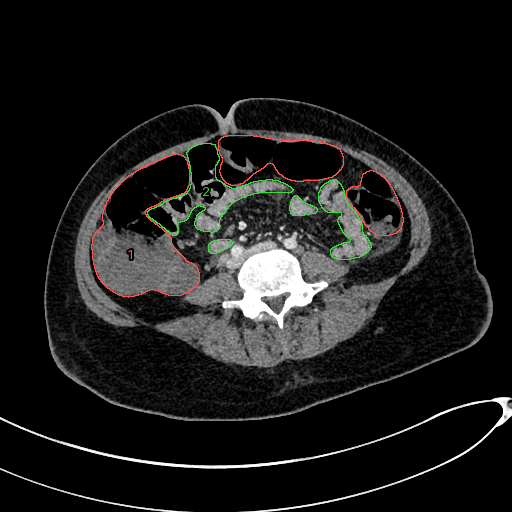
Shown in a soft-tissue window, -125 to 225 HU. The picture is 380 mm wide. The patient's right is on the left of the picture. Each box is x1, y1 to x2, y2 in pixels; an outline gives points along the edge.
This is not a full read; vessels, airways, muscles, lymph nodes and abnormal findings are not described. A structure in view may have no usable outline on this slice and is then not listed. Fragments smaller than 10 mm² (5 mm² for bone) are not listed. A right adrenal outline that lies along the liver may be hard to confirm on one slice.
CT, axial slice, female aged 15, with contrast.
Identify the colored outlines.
1: large intestine
2: small intestine
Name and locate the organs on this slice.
| Organ or tissue | Where |
|---|---|
| Small intestine | outline [201, 143, 215, 144, 219, 156, 215, 176, 226, 185, 235, 188, 253, 181, 272, 179, 287, 184, 293, 190, 288, 193, 259, 192, 234, 201, 220, 218, 219, 228, 213, 232, 195, 227, 196, 215, 205, 208, 199, 205, 191, 211, 186, 220, 178, 223, 178, 233, 172, 235, 150, 218, 147, 211, 187, 192, 191, 183, 191, 173, 186, 152, 192, 146]; outline [217, 239, 230, 239, 233, 243, 229, 247, 219, 252, 210, 253, 208, 251, 208, 244, 211, 241]; outline [294, 195, 297, 195, 304, 202, 316, 207, 317, 211, 315, 213, 304, 215, 292, 215, 289, 210, 289, 205]; outline [332, 179, 336, 179, 341, 184, 345, 198, 361, 221, 362, 231, 370, 242, 370, 249, 359, 257, 336, 259, 330, 254, 330, 249, 332, 247, 350, 240, 342, 232, 338, 224, 337, 219, 341, 213, 325, 211, 318, 201, 320, 187] |
| Large intestine | outline [175, 153, 187, 160, 189, 185, 184, 193, 165, 199, 145, 213, 169, 234, 173, 246, 185, 259, 197, 267, 199, 281, 181, 295, 168, 295, 154, 289, 134, 296, 119, 295, 100, 281, 92, 259, 92, 237, 103, 223, 104, 206, 113, 190, 128, 175]; outline [227, 135, 324, 142, 340, 149, 343, 165, 332, 177, 295, 181, 283, 177, 268, 163, 243, 183, 230, 185, 222, 179, 219, 172, 222, 158, 218, 150, 218, 140]; outline [369, 170, 376, 171, 383, 176, 397, 197, 403, 222, 401, 228, 396, 233, 377, 235, 370, 231, 346, 197, 346, 190, 352, 186, 359, 185, 362, 174] |
| Skeleton | outline [271, 250, 284, 250, 294, 257, 299, 265, 301, 278, 306, 283, 325, 282, 327, 284, 317, 291, 305, 305, 293, 305, 287, 310, 282, 316, 281, 327, 275, 317, 266, 311, 261, 311, 251, 318, 245, 315, 237, 304, 233, 303, 228, 307, 222, 305, 224, 302, 238, 301, 244, 297, 245, 290, 238, 280, 243, 264, 255, 254] with a hole [285, 291, 288, 291, 290, 295, 279, 314, 275, 314, 260, 299, 264, 295, 272, 296] |
| Outer skin contour | outline [249, 98, 295, 100, 326, 108, 388, 139, 427, 169, 451, 196, 469, 227, 475, 262, 491, 294, 489, 325, 475, 343, 452, 355, 399, 377, 280, 417, 188, 421, 115, 405, 67, 376, 50, 350, 44, 289, 50, 249, 62, 213, 95, 161, 138, 125, 182, 106, 201, 105, 223, 112] |